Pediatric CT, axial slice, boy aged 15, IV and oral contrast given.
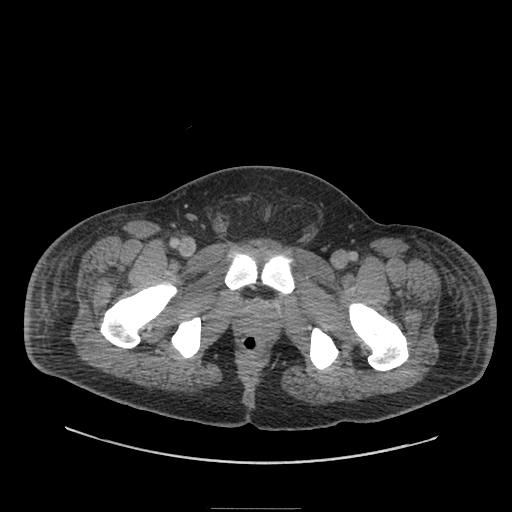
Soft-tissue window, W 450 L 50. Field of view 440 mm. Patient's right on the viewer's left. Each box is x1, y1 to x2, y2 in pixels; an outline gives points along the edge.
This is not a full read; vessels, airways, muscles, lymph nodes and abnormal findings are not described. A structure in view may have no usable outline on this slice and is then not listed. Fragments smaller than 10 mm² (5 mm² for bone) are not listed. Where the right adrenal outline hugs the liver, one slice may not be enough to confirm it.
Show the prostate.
At x1=236 y1=298 x2=278 y2=336.
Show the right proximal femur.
Outline [157, 285, 167, 285, 172, 289, 172, 292, 163, 308, 135, 331, 139, 337, 139, 341, 132, 347, 123, 347, 109, 340, 101, 331, 106, 312, 116, 303].
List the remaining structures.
Rectum: x1=239 y1=334 x2=265 y2=380
Left proximal femur: outline [351, 303, 367, 306, 398, 329, 405, 338, 408, 352, 408, 357, 405, 361, 386, 370, 376, 369, 369, 363, 368, 357, 374, 353, 374, 350, 355, 331, 350, 322, 349, 305]
Other bones: x1=171 y1=317 x2=201 y2=358; x1=225 y1=254 x2=257 y2=289; x1=262 y1=256 x2=294 y2=293; x1=310 y1=328 x2=338 y2=369
Outer skin contour: outline [237, 166, 278, 166, 307, 172, 339, 189, 377, 222, 427, 228, 464, 249, 485, 274, 497, 312, 493, 348, 479, 378, 433, 403, 381, 421, 273, 431, 253, 425, 220, 427, 159, 415, 107, 399, 34, 366, 24, 344, 26, 290, 36, 263, 61, 234, 105, 210, 153, 200, 201, 176]